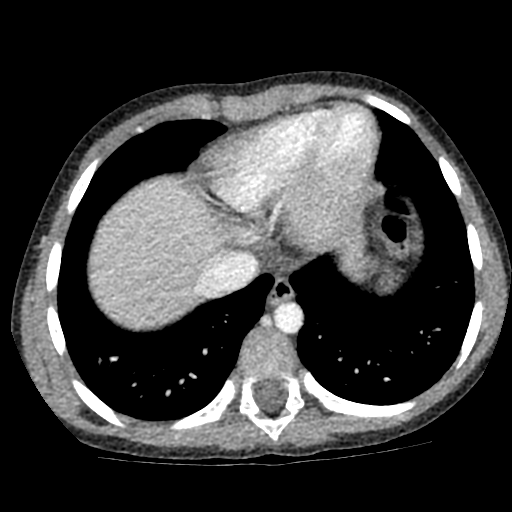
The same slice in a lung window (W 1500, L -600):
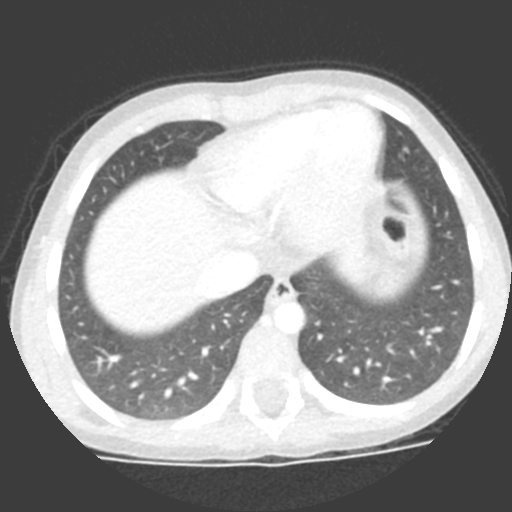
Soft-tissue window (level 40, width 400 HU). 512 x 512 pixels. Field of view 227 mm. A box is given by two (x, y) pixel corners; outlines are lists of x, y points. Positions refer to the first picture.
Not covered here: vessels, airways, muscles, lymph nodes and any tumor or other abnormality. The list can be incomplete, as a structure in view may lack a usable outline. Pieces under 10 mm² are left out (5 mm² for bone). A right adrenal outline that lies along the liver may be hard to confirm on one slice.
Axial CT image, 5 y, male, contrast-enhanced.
On this slice:
The vertebral canal is at (252, 376)-(287, 413). The right lung is at outline (180, 120) (210, 120) (220, 124) (223, 131) (202, 144) (196, 156) (183, 167) (146, 175) (131, 184) (99, 216) (85, 250) (83, 264) (85, 289) (91, 304) (113, 327) (130, 335) (146, 336) (168, 330) (201, 307) (242, 290) (263, 275) (268, 275) (272, 283) (265, 295) (261, 314) (241, 339) (235, 362) (214, 396) (186, 415) (147, 419) (109, 405) (80, 374) (60, 322) (58, 283) (68, 232) (94, 175) (132, 138) (166, 122). Heart at outline (338, 101) (358, 104) (371, 114) (375, 122) (374, 195) (359, 206) (351, 197) (332, 187) (300, 187) (279, 203) (274, 229) (268, 239) (255, 246) (235, 245) (209, 197) (188, 172) (195, 157) (230, 128). The esophagus is at outline (279, 276) (283, 276) (285, 278) (293, 292) (293, 295) (279, 304) (271, 308) (267, 308) (266, 304) (268, 296) (274, 287) (276, 278). Liver at outline (162, 173) (179, 174) (199, 187) (219, 218) (225, 239) (195, 279) (194, 288) (200, 299) (188, 314) (162, 327) (130, 331) (113, 323) (92, 296) (87, 279) (90, 244) (98, 221) (117, 199) (139, 181); outline (312, 187) (332, 190) (354, 203) (368, 258) (367, 272) (360, 282) (355, 281) (341, 267) (333, 251) (301, 254) (291, 249) (282, 238) (278, 224) (281, 205) (296, 192). The large bowel is at outline (390, 186) (402, 188) (411, 198) (421, 220) (423, 250) (404, 285) (394, 293) (381, 294) (368, 289) (363, 283) (371, 265) (368, 241) (370, 215) (379, 194). Bone at (46, 243)-(60, 290); outline (50, 307) (55, 311) (57, 315) (61, 331) (63, 334) (64, 349) (60, 354) (53, 344) (47, 323) (47, 312); outline (95, 160) (97, 162) (87, 187) (75, 207) (71, 211) (69, 211) (67, 206) (74, 186) (88, 166); outline (74, 380) (79, 382) (105, 404) (122, 424) (117, 425) (112, 423) (94, 411) (80, 397) (76, 391) (73, 384); outline (228, 380) (231, 381) (234, 387) (233, 396) (216, 420) (209, 421) (198, 426) (193, 426) (189, 428) (177, 429) (173, 427) (180, 420) (201, 410) (208, 405) (218, 395); outline (285, 376) (293, 378) (297, 381) (299, 386) (299, 396) (303, 401) (303, 405) (297, 410) (292, 419) (281, 430) (275, 440) (268, 433) (256, 425) (247, 414) (240, 411) (242, 390) (245, 381) (251, 377) (253, 378) (254, 381) (251, 382) (250, 389) (253, 400) (258, 407) (258, 411) (254, 415) (258, 419) (277, 420) (290, 414) (286, 407) (289, 395) (287, 385) (290, 382); outline (307, 373) (309, 373) (314, 380) (324, 389) (333, 395) (350, 402) (372, 406) (391, 406) (405, 403) (412, 403) (413, 405) (410, 408) (391, 416) (366, 417) (337, 412) (326, 407) (318, 397) (306, 388) (304, 384) (304, 376); outline (369, 96) (376, 97) (395, 106) (408, 117) (409, 122) (404, 122) (383, 109) (371, 104) (367, 100); (439, 157)-(460, 195); outline (478, 302) (480, 302) (482, 306) (482, 318) (480, 327) (469, 353) (458, 367) (457, 365) (462, 354) (462, 345) (472, 312) (475, 305); (468, 224)-(482, 269). Body surface (skin) at outline (307, 71) (362, 74) (403, 91) (438, 123) (475, 176) (510, 244) (511, 261) (507, 299) (510, 303) (483, 370) (467, 392) (438, 417) (407, 435) (368, 447) (295, 457) (188, 460) (127, 455) (86, 443) (69, 429) (40, 392) (20, 353) (12, 327) (12, 303) (22, 260) (38, 216) (62, 166) (80, 140) (101, 119) (149, 92) (184, 84) (244, 82).